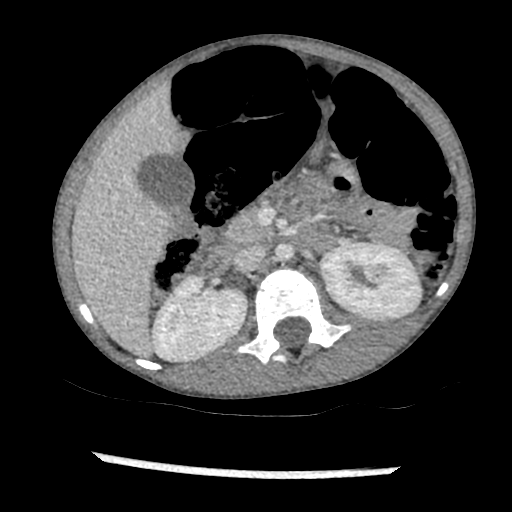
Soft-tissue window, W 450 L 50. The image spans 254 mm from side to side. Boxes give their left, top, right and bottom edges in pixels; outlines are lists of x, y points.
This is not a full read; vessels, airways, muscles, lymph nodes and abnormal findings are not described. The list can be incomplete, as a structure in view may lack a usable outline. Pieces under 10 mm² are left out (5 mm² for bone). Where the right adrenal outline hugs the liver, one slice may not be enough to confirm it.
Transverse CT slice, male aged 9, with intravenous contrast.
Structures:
| Structure | Location |
|---|---|
| Liver | outline (165, 79) (168, 80) (169, 112) (181, 133) (177, 149) (174, 153) (146, 153) (137, 162) (133, 173) (138, 191) (173, 219) (153, 258) (147, 279) (145, 305) (150, 350) (147, 359) (118, 344) (100, 325) (86, 302) (73, 266) (72, 221) (92, 165) (108, 135) (129, 110) |
| Gallbladder | outline (153, 153) (176, 156) (189, 168) (193, 179) (193, 189) (183, 207) (176, 210) (164, 209) (154, 203) (138, 187) (136, 183) (138, 166) (146, 156) |
| Large bowel | outline (248, 45) (282, 46) (324, 60) (367, 68) (392, 84) (428, 124) (449, 162) (458, 201) (458, 224) (451, 261) (436, 289) (426, 287) (409, 236) (416, 208) (387, 203) (368, 195) (356, 167) (333, 147) (322, 123) (301, 161) (238, 212) (196, 264) (172, 285) (155, 307) (149, 304) (148, 286) (154, 260) (174, 226) (176, 213) (189, 204) (196, 187) (191, 166) (178, 152) (183, 133) (171, 110) (170, 77) (191, 62) |
| Right kidney | outline (190, 273) (203, 280) (203, 291) (207, 288) (220, 290) (229, 287) (242, 291) (248, 301) (247, 315) (241, 328) (205, 357) (190, 362) (164, 361) (156, 355) (152, 345) (154, 316) (167, 295) |
| Duodenum | outline (223, 235) (225, 235) (233, 242) (249, 245) (244, 246) (235, 252) (231, 264) (223, 274) (212, 278) (203, 278) (199, 274) (199, 270) (212, 249); outline (305, 223) (311, 223) (331, 234) (334, 237) (332, 247) (325, 252) (319, 253) (310, 248) (299, 247) (288, 243) (272, 242) (272, 237) (274, 235) (296, 234) (299, 231) (300, 227) |
| Pancreas | outline (256, 204) (259, 206) (259, 209) (256, 213) (257, 222) (264, 227) (271, 226) (273, 228) (273, 231) (266, 237) (257, 241) (238, 242) (228, 237) (227, 231) (230, 225) (240, 215) |
| Small bowel | outline (290, 176) (293, 176) (295, 179) (295, 185) (298, 194) (305, 202) (313, 208) (311, 212) (297, 221) (290, 221) (282, 216) (272, 206) (268, 199) (268, 194) (270, 191); outline (323, 131) (328, 144) (327, 151) (323, 159) (319, 163) (315, 165) (309, 165) (306, 163) (305, 158); outline (362, 193) (384, 204) (415, 209) (407, 234) (413, 252) (411, 254) (391, 243) (370, 240) (363, 226) (341, 223) (336, 220) (335, 211) (351, 206) |
| Vertebral canal | left=275, top=316, right=309, bottom=346 |
| Stomach | left=298, top=159, right=360, bottom=209 |
| Left kidney | outline (356, 242) (387, 244) (408, 256) (415, 266) (423, 291) (420, 303) (412, 312) (394, 319) (367, 319) (349, 313) (329, 295) (320, 272) (320, 260) (329, 251) |
| Bone | left=79, top=304, right=93, bottom=322; left=136, top=359, right=160, bottom=369; outline (284, 269) (296, 271) (312, 283) (318, 296) (321, 314) (327, 322) (334, 326) (348, 325) (349, 329) (331, 345) (325, 347) (308, 340) (312, 328) (305, 317) (287, 315) (279, 319) (273, 328) (273, 336) (279, 347) (264, 363) (253, 353) (240, 352) (238, 349) (253, 341) (258, 335) (256, 296) (261, 283) (268, 275); left=274, top=355, right=284, bottom=361; left=437, top=283, right=447, bottom=295 |
| Body surface (skin) | outline (282, 36) (313, 38) (353, 50) (402, 74) (438, 104) (459, 139) (471, 173) (475, 223) (469, 259) (457, 288) (432, 323) (404, 351) (367, 375) (330, 387) (254, 399) (208, 399) (174, 393) (108, 358) (72, 316) (58, 282) (52, 247) (53, 216) (60, 186) (90, 133) (122, 98) (148, 76) (205, 48) |